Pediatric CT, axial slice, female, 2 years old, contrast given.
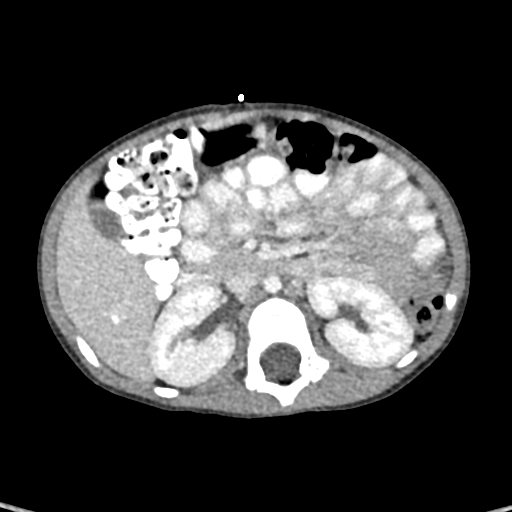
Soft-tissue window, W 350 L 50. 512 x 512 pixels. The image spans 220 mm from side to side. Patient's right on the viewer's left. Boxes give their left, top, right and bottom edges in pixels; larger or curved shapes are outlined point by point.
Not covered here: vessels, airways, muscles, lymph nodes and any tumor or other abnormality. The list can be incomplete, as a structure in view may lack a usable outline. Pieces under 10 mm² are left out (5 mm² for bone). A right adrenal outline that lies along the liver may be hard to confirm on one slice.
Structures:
[{"structure": "spinal canal", "location": ["left=261, top=343, right=300, bottom=380"]},
{"structure": "liver", "location": ["outline (88, 181) (91, 184) (85, 201) (85, 217) (89, 227) (105, 242) (134, 256) (150, 279) (155, 293) (155, 313) (143, 349) (152, 381) (138, 381) (106, 364) (68, 316) (59, 296) (56, 243) (60, 222) (75, 192)"]},
{"structure": "gallbladder", "location": ["left=87, top=204, right=122, bottom=242"]},
{"structure": "stomach", "location": ["left=197, top=120, right=261, bottom=172"]},
{"structure": "pancreas", "location": ["left=215, top=247, right=254, bottom=270"]},
{"structure": "duodenum", "location": ["left=175, top=264, right=219, bottom=287"]},
{"structure": "small intestine", "location": ["outline (383, 151) (408, 170) (411, 180) (433, 203) (447, 248) (442, 258) (401, 303) (381, 284) (367, 277) (340, 272) (301, 276) (283, 268) (287, 260) (324, 250) (330, 245) (319, 238) (255, 235) (225, 246) (211, 263) (182, 257) (181, 243) (185, 234) (182, 211) (210, 176) (264, 154) (280, 163) (291, 177) (305, 174) (321, 178) (329, 175) (337, 165) (364, 164)"]},
{"structure": "large intestine", "location": ["outline (201, 121) (205, 127) (195, 156) (199, 183) (182, 205) (179, 216) (182, 230) (177, 246) (179, 269) (171, 294) (159, 301) (152, 278) (140, 257) (120, 242) (124, 224) (119, 214) (112, 207) (90, 202) (88, 198) (102, 166) (115, 153) (179, 126)", "outline (263, 114) (293, 115) (318, 120) (334, 130) (346, 130) (365, 136) (381, 149) (375, 156) (360, 163) (334, 163) (331, 169) (322, 175) (308, 172) (291, 174) (280, 160) (263, 149) (262, 129) (254, 119)", "outline (447, 256) (451, 259) (451, 266) (445, 289) (443, 309) (433, 328) (425, 334) (419, 333) (406, 313) (406, 300)"]},
{"structure": "right kidney", "location": ["outline (196, 282) (214, 284) (221, 301) (193, 329) (192, 338) (200, 340) (225, 322) (233, 330) (235, 348) (226, 364) (208, 380) (196, 387) (179, 387) (154, 375) (146, 346) (165, 303) (178, 290)"]},
{"structure": "left kidney", "location": ["outline (324, 275) (359, 278) (384, 290) (411, 326) (413, 339) (407, 352) (384, 367) (364, 367) (338, 352) (325, 337) (326, 319) (313, 308) (306, 292) (309, 280)"]},
{"structure": "skeleton", "location": ["left=77, top=337, right=98, bottom=366", "left=154, top=387, right=177, bottom=397", "outline (272, 298) (283, 299) (301, 312) (314, 351) (328, 362) (328, 367) (321, 377) (314, 382) (310, 380) (287, 405) (282, 405) (270, 393) (249, 389) (245, 380) (248, 375) (248, 348) (251, 340) (248, 324) (253, 311) with a hole (275, 341) (290, 343) (301, 354) (301, 377) (288, 386) (267, 382) (259, 365) (259, 354)", "left=398, top=351, right=416, bottom=366", "left=446, top=294, right=456, bottom=309"]},
{"structure": "outer skin contour", "location": ["outline (241, 100) (288, 103) (322, 110) (395, 141) (438, 177) (459, 211) (470, 256) (469, 290) (461, 319) (438, 357) (413, 380) (387, 397) (348, 409) (264, 418) (161, 409) (112, 393) (90, 380) (67, 355) (48, 323) (37, 280) (38, 241) (46, 213) (67, 179) (103, 147) (150, 121) (193, 106)"]}]